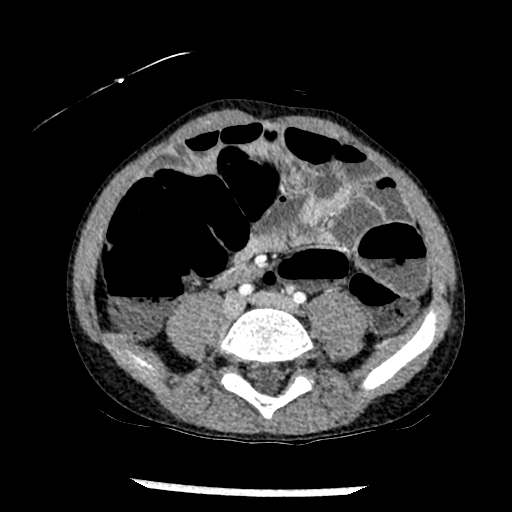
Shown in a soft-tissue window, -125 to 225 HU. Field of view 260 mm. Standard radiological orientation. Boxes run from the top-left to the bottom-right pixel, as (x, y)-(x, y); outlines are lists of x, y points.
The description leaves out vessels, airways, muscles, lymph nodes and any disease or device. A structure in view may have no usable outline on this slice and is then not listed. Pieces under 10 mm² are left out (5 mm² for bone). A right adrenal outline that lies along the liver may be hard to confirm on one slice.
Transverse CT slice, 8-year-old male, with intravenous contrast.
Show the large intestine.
Outline (249, 158) (267, 162) (277, 170) (279, 190) (263, 219) (254, 226) (247, 245) (234, 252) (229, 263) (217, 275) (191, 281) (154, 336) (135, 340) (121, 334) (112, 324) (106, 309) (100, 267) (106, 228) (118, 201) (138, 178) (159, 167) (172, 167) (189, 174) (212, 172) (219, 175) (228, 164); outline (307, 247) (330, 247) (344, 252) (349, 257) (351, 272) (368, 274) (393, 290) (415, 298) (419, 307) (399, 330) (376, 333) (342, 283) (314, 292) (306, 292) (283, 282) (271, 288) (260, 283) (264, 270) (273, 268) (284, 255); about 65.8 cm² on this slice.
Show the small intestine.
Outline (254, 120) (286, 123) (343, 140) (365, 152) (391, 174) (426, 245) (429, 280) (423, 294) (417, 296) (400, 291) (358, 265) (347, 251) (319, 243) (304, 243) (284, 251) (260, 253) (249, 260) (260, 268) (255, 277) (228, 289) (212, 285) (217, 276) (232, 266) (237, 254) (250, 244) (256, 227) (266, 219) (280, 194) (286, 190) (279, 168) (269, 161) (248, 156) (228, 161) (218, 173) (214, 170) (193, 172) (166, 164) (145, 173) (141, 171) (155, 154) (182, 138); about 58.3 cm² on this slice.
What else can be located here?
- Skeleton: outline (267, 308) (292, 316) (305, 331) (312, 346) (291, 359) (275, 361) (245, 359) (222, 348) (222, 342) (240, 317) (252, 310); outline (227, 373) (234, 373) (259, 394) (272, 398) (283, 396) (291, 387) (295, 379) (299, 376) (308, 380) (311, 384) (311, 388) (275, 409) (271, 417) (267, 418) (252, 403) (235, 392) (225, 388) (221, 382) (221, 379); outline (430, 312) (435, 315) (435, 330) (429, 345) (383, 383) (373, 388) (366, 388) (364, 386) (364, 381) (372, 370) (400, 350) (419, 330) (426, 316)
- Outer skin contour: outline (222, 99) (310, 106) (344, 117) (404, 164) (439, 208) (453, 238) (461, 268) (465, 303) (463, 333) (455, 360) (443, 382) (427, 401) (408, 415) (370, 431) (331, 439) (288, 443) (211, 439) (170, 429) (129, 411) (97, 384) (84, 365) (68, 320) (66, 277) (74, 236) (88, 204) (110, 173) (136, 149) (186, 112)